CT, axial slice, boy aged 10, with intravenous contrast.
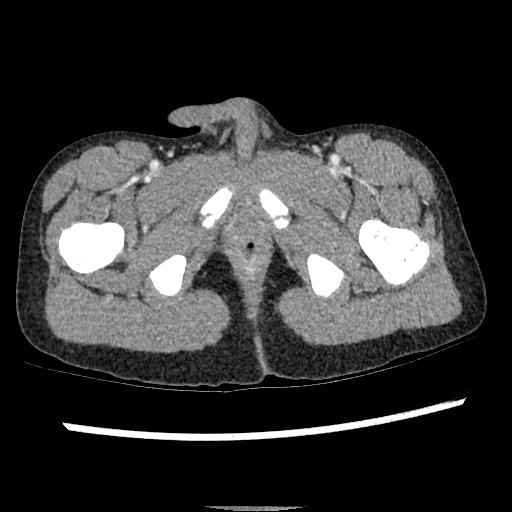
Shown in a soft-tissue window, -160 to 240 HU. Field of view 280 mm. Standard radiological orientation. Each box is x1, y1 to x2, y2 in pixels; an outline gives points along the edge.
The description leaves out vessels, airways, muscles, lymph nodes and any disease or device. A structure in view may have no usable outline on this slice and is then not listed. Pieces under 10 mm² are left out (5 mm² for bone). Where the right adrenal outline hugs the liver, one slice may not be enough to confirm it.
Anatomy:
Rectum: outline [245, 235, 252, 236, 257, 240, 259, 244, 260, 253, 253, 261, 248, 261, 244, 259, 240, 253, 239, 243]
Prostate: x1=235 y1=210 x2=255 y2=228
Right proximal femur: outline [79, 222, 95, 224, 115, 222, 121, 225, 124, 230, 124, 246, 120, 253, 107, 265, 88, 273, 79, 273, 72, 270, 59, 251, 59, 240, 64, 230]
Left proximal femur: outline [368, 219, 376, 219, 391, 226, 409, 229, 429, 247, 430, 253, 427, 262, 406, 282, 398, 285, 389, 283, 361, 249, 358, 242, 358, 231, 361, 223]
Other bones: outline [174, 255, 182, 255, 186, 260, 186, 265, 184, 268, 182, 282, 179, 290, 173, 295, 166, 295, 160, 293, 156, 289, 149, 275, 162, 262]; outline [221, 188, 227, 188, 231, 192, 231, 196, 227, 206, 220, 216, 214, 220, 212, 225, 206, 227, 202, 223, 210, 215, 208, 213, 204, 215, 201, 212, 201, 209, 203, 205]; outline [265, 189, 276, 196, 287, 208, 288, 210, 285, 215, 276, 215, 272, 217, 262, 207, 260, 201, 260, 193]; x1=274 y1=218 x2=287 y2=228; outline [311, 254, 317, 254, 329, 260, 343, 273, 343, 277, 341, 279, 340, 284, 327, 296, 318, 295, 313, 290, 311, 285, 311, 280, 307, 268, 307, 259]
Skin surface: outline [230, 98, 257, 102, 280, 123, 296, 132, 370, 123, 406, 132, 426, 146, 451, 186, 483, 279, 485, 311, 477, 328, 443, 346, 352, 375, 323, 380, 277, 379, 250, 385, 212, 387, 177, 387, 120, 379, 67, 365, 33, 346, 24, 335, 17, 316, 16, 276, 24, 209, 44, 166, 60, 150, 82, 138, 116, 131, 167, 134, 173, 129, 173, 117, 179, 109]